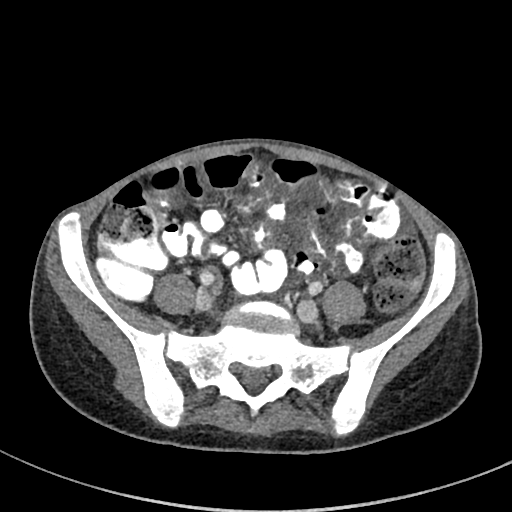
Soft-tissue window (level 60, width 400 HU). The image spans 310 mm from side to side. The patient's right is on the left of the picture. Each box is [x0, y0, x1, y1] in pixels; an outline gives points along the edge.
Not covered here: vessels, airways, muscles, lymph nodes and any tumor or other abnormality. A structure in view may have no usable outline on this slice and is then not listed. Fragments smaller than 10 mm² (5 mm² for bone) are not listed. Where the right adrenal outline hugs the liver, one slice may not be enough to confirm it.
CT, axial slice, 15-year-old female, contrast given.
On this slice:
Large intestine: outline 134,179 142,184 151,198 159,225 158,239 169,258 164,269 154,276 150,294 140,302 113,295 100,279 93,259 97,253 96,232 106,207 117,189; outline 401,235 413,235 419,239 425,256 425,279 419,293 408,306 394,312 382,312 376,307 372,294 372,284 375,279 372,257 379,245. Small intestine: outline 224,153 252,153 261,160 302,157 319,164 330,178 376,183 399,201 401,229 396,236 372,249 367,267 359,275 343,279 303,276 274,293 240,295 232,286 229,273 219,262 174,258 168,253 160,238 161,224 147,185 148,176 162,168. Skeleton at outline 72,212 79,215 85,263 100,295 130,326 153,335 164,335 164,361 183,396 183,410 174,426 162,423 152,412 145,398 139,364 129,338 72,281 64,267 58,227 62,218; outline 440,233 448,236 454,244 455,275 451,290 384,354 367,393 363,413 351,431 338,433 332,417 338,396 348,380 348,368 330,375 308,393 290,387 255,411 244,400 221,394 214,384 198,387 190,375 190,367 166,354 171,332 204,337 215,335 231,325 260,333 292,333 301,344 314,348 348,346 346,366 349,368 354,353 372,348 391,337 419,309 432,280 434,248 with a hole 234,361 254,367 277,363 282,367 282,374 260,394 250,396 227,369; outline 249,302 269,302 275,304 283,308 289,314 290,317 289,319 283,319 279,316 276,317 270,314 242,312 239,310 241,306. Outer skin contour: outline 246,138 294,142 345,158 408,194 456,236 465,251 475,283 481,360 470,392 450,414 414,431 346,451 305,455 204,451 150,443 113,431 77,411 51,386 34,352 29,306 38,252 55,218 70,206 123,184 143,168 177,152 202,144.